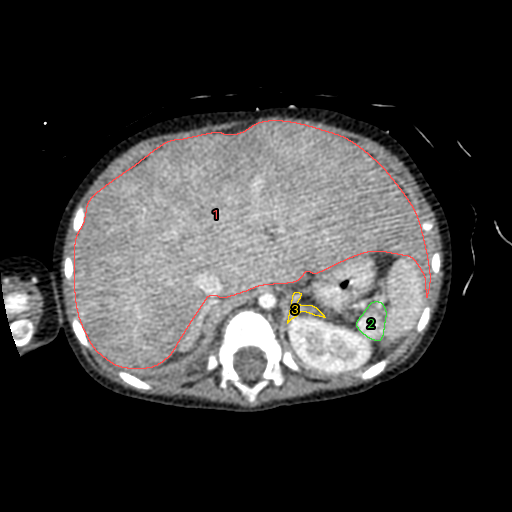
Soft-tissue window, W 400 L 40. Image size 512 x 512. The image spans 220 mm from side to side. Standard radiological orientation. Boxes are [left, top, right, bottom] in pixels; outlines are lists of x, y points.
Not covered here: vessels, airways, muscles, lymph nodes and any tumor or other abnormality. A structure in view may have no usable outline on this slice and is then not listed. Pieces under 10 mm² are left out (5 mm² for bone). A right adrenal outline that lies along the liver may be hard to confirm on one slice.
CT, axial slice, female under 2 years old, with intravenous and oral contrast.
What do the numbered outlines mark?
1: liver
2: pancreas
3: left adrenal gland
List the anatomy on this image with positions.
Spinal canal: [233, 345, 267, 379]
Liver: outline 268,120 296,122 343,136 386,170 412,205 421,227 430,273 427,297 424,275 411,257 368,251 317,273 306,271 293,282 259,285 227,297 210,295 171,354 162,362 146,368 113,364 90,343 75,302 74,244 88,201 106,184 167,141 211,132 236,134
Spleen: outline 403,257 408,258 415,265 421,276 423,285 422,305 409,332 399,339 388,342 383,338 389,310 389,302 385,290 386,279 394,262
Stomach: outline 368,254 375,261 376,276 367,293 342,308 325,310 310,294 308,289 310,281 354,258
Pancreas: [356, 301, 386, 340]
Right adrenal gland: outline 212,297 217,298 220,301 212,305 205,315 197,341 188,351 179,352 177,348 187,331 205,304
Left adrenal gland: [287, 292, 325, 323]
Left kidney: outline 299,316 318,318 357,331 371,342 371,356 359,367 342,372 324,371 308,365 296,354 288,336 289,324
Bones: [6, 296, 25, 311]; [11, 320, 34, 345]; [64, 258, 73, 277]; [73, 209, 83, 230]; [73, 320, 87, 345]; [120, 372, 149, 388]; outline 245,311 259,314 267,321 281,351 278,361 281,378 279,384 276,384 273,379 267,379 263,376 268,360 266,353 261,348 256,345 244,345 233,353 232,366 238,376 237,381 239,383 252,389 261,382 266,382 252,400 231,379 226,379 225,386 222,386 224,368 219,355 228,324 235,316; [283, 352, 297, 369]; [362, 362, 385, 378]; [417, 308, 429, 330]; [431, 254, 439, 272]
Skin surface: outline 285,105 326,107 381,128 406,150 437,198 451,238 451,289 439,328 415,363 395,377 352,395 259,411 226,411 179,407 123,395 94,379 63,343 26,348 13,339 1,306 1,260 18,256 40,257 50,250 70,198 105,152 133,132 167,118 201,111